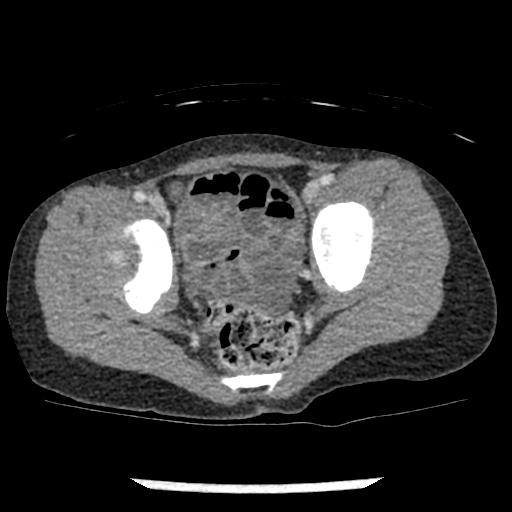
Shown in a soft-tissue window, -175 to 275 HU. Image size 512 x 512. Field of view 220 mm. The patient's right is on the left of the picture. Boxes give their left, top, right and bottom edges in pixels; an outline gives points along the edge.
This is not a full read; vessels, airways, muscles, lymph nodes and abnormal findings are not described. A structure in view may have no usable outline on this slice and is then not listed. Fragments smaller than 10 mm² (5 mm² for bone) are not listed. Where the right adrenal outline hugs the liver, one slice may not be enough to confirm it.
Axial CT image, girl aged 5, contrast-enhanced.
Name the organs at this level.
Small intestine, large intestine, rectum, uterus and cervix and right femoral head.
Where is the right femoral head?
At left=110, top=250, right=125, bottom=264.
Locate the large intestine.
At left=167, top=180, right=186, bottom=202.
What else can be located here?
Small intestine: outline (234, 169) (262, 172) (281, 183) (298, 199) (306, 220) (301, 263) (297, 274) (287, 281) (225, 295) (202, 293) (189, 286) (182, 277) (183, 263) (174, 234) (176, 209) (193, 178) with a hole (256, 239) (266, 242) (266, 248) (261, 252) (251, 248)
Rectum: outline (213, 297) (241, 300) (275, 315) (287, 312) (295, 314) (301, 324) (301, 337) (294, 361) (279, 370) (257, 373) (240, 374) (222, 369) (217, 360) (215, 337) (200, 326) (206, 302)
Uterus and cervix: left=252, top=241, right=265, bottom=250
Other bones: outline (142, 219) (154, 221) (163, 230) (172, 257) (170, 286) (146, 313) (141, 313) (130, 307) (126, 301) (124, 290) (125, 284) (136, 275) (138, 264) (142, 260) (140, 247) (134, 236) (131, 232) (127, 235) (124, 230); outline (271, 373) (280, 373) (281, 377) (275, 383) (270, 391) (270, 386) (268, 384) (254, 387) (238, 387) (232, 389) (222, 382) (223, 378) (235, 377) (238, 375); outline (343, 202) (361, 204) (368, 211) (372, 219) (373, 237) (369, 263) (362, 280) (349, 290) (339, 291) (328, 285) (319, 270) (312, 247) (312, 232) (314, 222) (322, 209) (330, 204)
Skin surface: outline (237, 133) (272, 134) (329, 146) (386, 152) (415, 164) (435, 178) (463, 213) (493, 286) (496, 320) (484, 350) (465, 366) (439, 377) (353, 385) (332, 391) (296, 413) (248, 419) (192, 419) (101, 407) (61, 396) (38, 383) (23, 360) (4, 305) (4, 287) (12, 251) (28, 217) (46, 199) (77, 180) (136, 162) (191, 140)